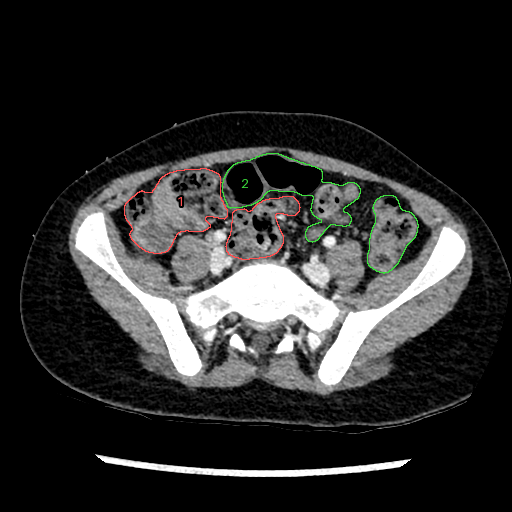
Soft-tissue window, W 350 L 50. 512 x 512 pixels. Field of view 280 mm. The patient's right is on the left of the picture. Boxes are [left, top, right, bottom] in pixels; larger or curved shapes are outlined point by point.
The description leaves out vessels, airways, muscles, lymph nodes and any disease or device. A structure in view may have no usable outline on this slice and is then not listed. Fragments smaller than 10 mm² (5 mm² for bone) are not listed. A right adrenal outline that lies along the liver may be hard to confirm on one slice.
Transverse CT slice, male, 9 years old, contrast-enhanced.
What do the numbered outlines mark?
1: small intestine
2: large intestine
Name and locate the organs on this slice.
- Small intestine: outline 200,168 219,174 220,196 227,209 227,216 224,219 207,216 205,219 210,227 203,231 179,232 165,252 153,253 139,247 129,235 132,228 124,215 125,203 141,190 151,192 159,179 169,172; outline 282,196 293,196 300,207 295,215 282,213 275,215 283,235 283,243 278,251 270,256 249,259 241,259 228,254 225,246 231,230 232,212 244,208 249,211 262,200; 26.6 cm²
- Large intestine: outline 266,153 278,153 321,169 323,182 339,185 356,183 360,188 359,196 343,209 351,217 349,225 331,224 317,240 308,241 305,237 307,227 321,220 310,210 313,197 293,191 270,190 251,205 228,207 222,192 227,170 237,162; outline 383,195 395,196 400,207 411,212 418,224 415,237 406,246 398,263 391,270 384,273 376,271 367,263 369,238 375,222 372,207 375,200; 25.3 cm²
- Bones: outline 96,213 103,216 110,247 129,280 144,293 168,300 175,306 201,363 196,373 186,375 176,368 157,324 140,301 76,246 76,235 80,226 87,217; outline 257,264 286,268 337,308 338,313 331,324 316,333 319,342 315,346 309,340 312,329 293,314 286,315 278,329 258,321 244,327 243,317 236,311 226,313 208,327 192,321 186,309 191,296 212,288 247,266; [206, 331, 213, 339]; [230, 335, 244, 349]; [278, 336, 293, 352]; outline 444,228 454,231 463,241 464,251 457,264 438,281 385,315 366,335 341,378 331,384 323,382 318,375 320,365 336,340 346,317 351,312 380,308 403,292 427,263
- Skin surface: outline 248,110 324,114 363,126 453,189 484,220 510,266 510,298 487,363 471,392 458,405 417,421 382,428 319,429 186,420 110,407 66,387 38,361 22,326 20,286 34,235 59,194 100,162 170,126 209,114